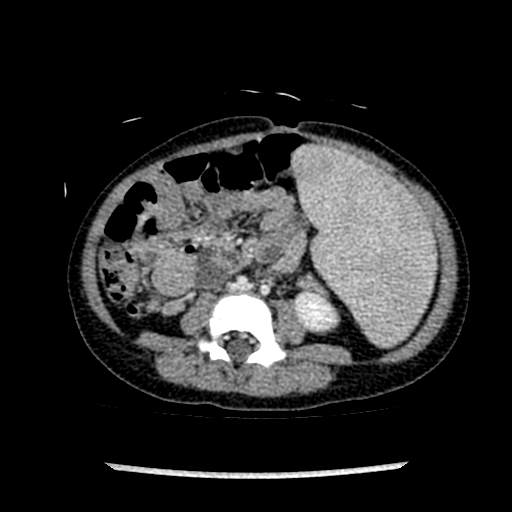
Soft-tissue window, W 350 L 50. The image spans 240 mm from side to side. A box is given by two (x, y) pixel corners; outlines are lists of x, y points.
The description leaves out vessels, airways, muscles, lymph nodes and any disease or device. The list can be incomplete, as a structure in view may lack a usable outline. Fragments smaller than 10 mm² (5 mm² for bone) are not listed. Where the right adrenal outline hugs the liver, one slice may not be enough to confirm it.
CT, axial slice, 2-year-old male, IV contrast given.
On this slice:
[{"structure": "large intestine", "location": ["outline (119, 202) (130, 207) (138, 217) (132, 241) (140, 265) (137, 298) (142, 314) (137, 318) (131, 317) (109, 299) (97, 265) (97, 253) (104, 224) (112, 208)", "outline (279, 131) (298, 131) (304, 134) (308, 139) (293, 149) (291, 153) (290, 175) (273, 184) (267, 184) (264, 181) (258, 158) (252, 153) (243, 152) (240, 145) (243, 141) (250, 138)", "outline (304, 271) (308, 271) (313, 274) (327, 288) (330, 293) (329, 297) (317, 291) (303, 289) (296, 285) (296, 280)"], "area": "13.7 cm²"},
{"structure": "small intestine", "location": ["outline (224, 147) (235, 147) (240, 154) (252, 156) (258, 163) (261, 183) (265, 187) (284, 181) (291, 185) (308, 226) (305, 253) (290, 273) (276, 273) (252, 261) (217, 291) (197, 288) (188, 291) (183, 297) (184, 309) (176, 314) (163, 317) (158, 312) (149, 312) (146, 306) (151, 291) (151, 267) (140, 260) (135, 245) (141, 216) (123, 196) (138, 177) (165, 160)"], "area": "44.5 cm²"},
{"structure": "spleen", "location": ["outline (304, 144) (337, 148) (383, 170) (412, 194) (431, 224) (437, 258) (431, 295) (410, 334) (391, 347) (379, 347) (366, 336) (350, 309) (314, 264) (311, 245) (317, 229) (302, 207) (293, 163) (295, 150)"], "area": "42.1 cm²"},
{"structure": "left kidney", "location": ["(294, 291)-(339, 333)"], "area": "3.2 cm²"},
{"structure": "bones", "location": ["(200, 343)-(228, 360)", "outline (241, 295) (259, 300) (268, 309) (271, 330) (275, 341) (285, 354) (281, 359) (266, 366) (248, 361) (248, 358) (261, 345) (261, 342) (250, 331) (230, 329) (219, 334) (212, 333) (209, 321) (213, 316) (216, 305) (225, 298)"]},
{"structure": "skin surface", "location": ["outline (229, 116) (258, 116) (283, 128) (312, 121) (355, 128) (404, 156) (437, 188) (463, 235) (470, 283) (465, 319) (457, 339) (430, 372) (401, 389) (370, 399) (303, 411) (230, 411) (182, 405) (152, 397) (118, 378) (90, 351) (76, 324) (67, 287) (70, 250) (84, 216) (104, 188) (140, 156) (185, 130)"]}]